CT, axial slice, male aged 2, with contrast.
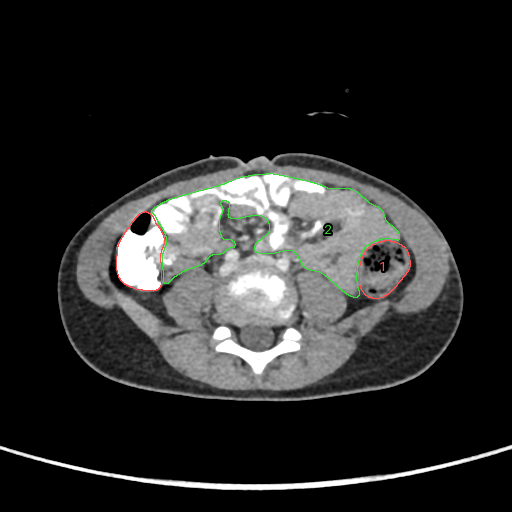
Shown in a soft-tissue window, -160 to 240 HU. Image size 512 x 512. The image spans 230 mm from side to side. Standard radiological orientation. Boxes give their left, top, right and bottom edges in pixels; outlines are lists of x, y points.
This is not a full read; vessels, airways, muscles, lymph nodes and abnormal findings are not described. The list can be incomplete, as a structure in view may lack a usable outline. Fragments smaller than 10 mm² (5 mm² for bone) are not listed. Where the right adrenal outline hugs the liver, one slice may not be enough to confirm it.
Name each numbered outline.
1: large bowel
2: small bowel
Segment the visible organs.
Large bowel: outline (144, 211) (153, 216) (164, 237) (160, 254) (161, 285) (156, 290) (130, 287) (120, 280) (116, 270) (118, 243) (134, 218); outline (384, 240) (394, 241) (404, 246) (409, 255) (410, 266) (406, 274) (388, 294) (383, 297) (372, 298) (365, 295) (360, 288) (359, 265) (365, 250) (372, 244); area 10.7 cm². Small bowel: outline (266, 173) (307, 180) (328, 188) (353, 189) (378, 206) (385, 219) (398, 231) (398, 240) (379, 239) (362, 251) (356, 274) (357, 297) (346, 294) (322, 273) (305, 268) (292, 250) (256, 252) (255, 243) (269, 230) (267, 220) (260, 215) (230, 218) (227, 214) (229, 203) (225, 200) (220, 203) (223, 210) (219, 230) (224, 239) (234, 241) (234, 247) (211, 255) (201, 265) (183, 271) (168, 283) (163, 282) (162, 253) (166, 237) (151, 210) (177, 196) (242, 176); area 32.7 cm². The bone is at outline (221, 327) (224, 327) (228, 330) (229, 338) (233, 342) (253, 352) (263, 352) (275, 347) (282, 341) (286, 331) (289, 329) (293, 329) (299, 334) (299, 346) (293, 351) (277, 355) (271, 359) (260, 372) (256, 372) (240, 356) (217, 349) (219, 342) (214, 334) (217, 329); outline (254, 273) (258, 273) (262, 276) (275, 276) (283, 282) (284, 290) (280, 300) (277, 303) (272, 303) (260, 289) (250, 288) (242, 294) (236, 294) (232, 291) (231, 287) (234, 282) (242, 276). The body surface (skin) is at outline (290, 153) (324, 156) (375, 176) (415, 202) (438, 227) (452, 252) (462, 287) (459, 322) (439, 357) (414, 378) (392, 387) (294, 401) (208, 399) (149, 391) (114, 381) (86, 363) (66, 334) (57, 294) (62, 257) (79, 229) (118, 198) (179, 166) (209, 157) (255, 158).